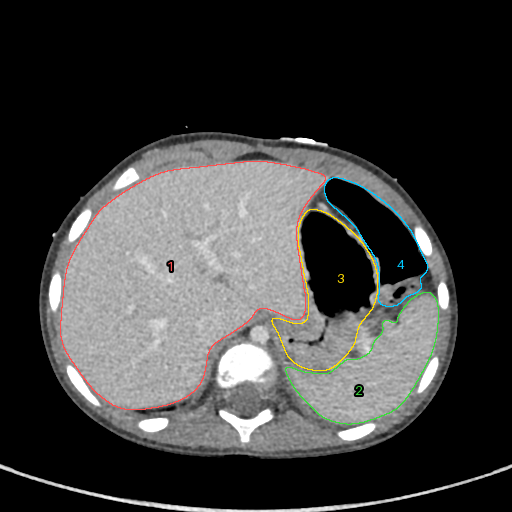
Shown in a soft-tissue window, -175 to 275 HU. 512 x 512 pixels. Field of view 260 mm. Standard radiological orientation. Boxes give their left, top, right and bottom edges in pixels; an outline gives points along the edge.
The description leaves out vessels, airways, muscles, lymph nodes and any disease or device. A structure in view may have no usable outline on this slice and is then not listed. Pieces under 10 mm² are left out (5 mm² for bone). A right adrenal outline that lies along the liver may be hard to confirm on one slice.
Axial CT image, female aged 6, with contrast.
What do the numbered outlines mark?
1: liver
2: spleen
3: stomach
4: large intestine
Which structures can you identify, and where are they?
[{"structure": "liver", "location": ["outline (243, 161) (286, 164) (325, 176) (324, 182) (303, 208) (296, 227) (305, 292) (303, 316) (291, 319) (260, 308) (246, 323) (211, 347) (203, 378) (186, 397) (145, 409) (124, 409) (112, 405) (86, 382) (66, 353) (60, 336) (65, 273) (76, 245) (103, 206) (142, 180) (167, 170)"]},
{"structure": "spinal canal", "location": ["left=231, top=384, right=260, bottom=413"]},
{"structure": "stomach", "location": ["outline (309, 209) (326, 212) (350, 229) (369, 252) (377, 273) (375, 302) (359, 325) (353, 346) (336, 365) (326, 370) (307, 369) (294, 363) (287, 356) (271, 321) (272, 318) (280, 318) (301, 323) (307, 318) (308, 294) (298, 246) (298, 226)"]},
{"structure": "spleen", "location": ["outline (422, 292) (430, 292) (437, 301) (437, 332) (431, 355) (405, 400) (391, 412) (359, 423) (339, 423) (319, 415) (295, 390) (285, 368) (327, 373) (346, 359) (365, 355) (381, 333) (382, 322) (395, 322) (407, 302)"]},
{"structure": "large intestine", "location": ["outline (332, 177) (349, 180) (375, 194) (411, 230) (428, 267) (420, 278) (421, 288) (397, 305) (380, 304) (379, 272) (374, 256) (356, 228) (327, 201) (324, 185)"]},
{"structure": "bones", "location": ["left=50, top=275, right=61, bottom=308", "outline (69, 367) (73, 368) (79, 374) (89, 391) (96, 399) (96, 404) (89, 401) (73, 384) (67, 371)", "left=69, top=210, right=90, bottom=240", "left=115, top=168, right=137, bottom=188", "left=140, top=418, right=167, bottom=431", "left=218, top=344, right=271, bottom=387", "outline (265, 410) (267, 410) (270, 413) (271, 417) (267, 421) (257, 426) (251, 432) (249, 438) (246, 441) (243, 441) (241, 439) (239, 432) (221, 415) (221, 412) (224, 411) (238, 418) (248, 420) (254, 418)", "left=340, top=424, right=373, bottom=439", "left=416, top=228, right=431, bottom=254", "left=419, top=359, right=437, bottom=390", "left=438, top=284, right=447, bottom=307"]},
{"structure": "skin surface", "location": ["outline (191, 132) (307, 138) (328, 144) (382, 169) (399, 183) (423, 213) (451, 267) (457, 299) (457, 329) (451, 360) (437, 391) (420, 414) (396, 435) (363, 449) (312, 457) (185, 455) (145, 447) (119, 437) (88, 416) (66, 393) (48, 359) (40, 325) (40, 282) (52, 239) (79, 199) (120, 161) (156, 140)"]}]